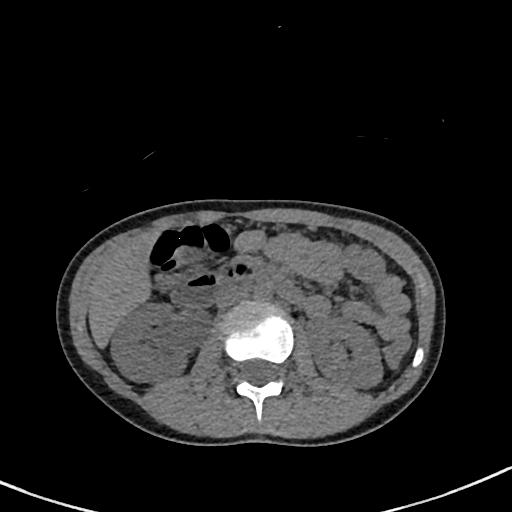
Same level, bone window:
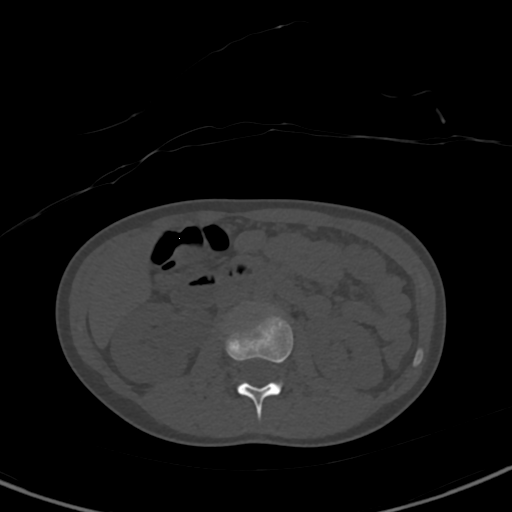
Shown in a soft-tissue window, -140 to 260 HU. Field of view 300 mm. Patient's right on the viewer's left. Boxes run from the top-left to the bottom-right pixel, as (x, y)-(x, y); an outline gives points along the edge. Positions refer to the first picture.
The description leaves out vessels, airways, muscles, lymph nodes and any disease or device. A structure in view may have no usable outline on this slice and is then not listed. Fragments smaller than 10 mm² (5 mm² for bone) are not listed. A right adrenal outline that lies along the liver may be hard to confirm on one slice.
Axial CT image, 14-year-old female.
Structures:
[{"structure": "vertebral canal", "location": ["(240, 358)-(274, 384)"]},
{"structure": "liver", "location": ["outline (155, 228) (162, 230) (153, 241) (147, 257) (151, 294) (118, 322) (102, 349) (92, 337) (88, 317) (90, 297) (98, 272) (120, 243)"]},
{"structure": "gallbladder", "location": ["(182, 250)-(205, 266)"]},
{"structure": "pancreas", "location": ["(230, 254)-(249, 262)"]},
{"structure": "duodenum", "location": ["outline (259, 257) (267, 260) (297, 282) (305, 294) (305, 302) (302, 306) (286, 301) (273, 284) (259, 279) (244, 279) (216, 288) (213, 291) (215, 303) (207, 308) (184, 309) (175, 305) (170, 299) (169, 293) (174, 288) (194, 276) (216, 270) (227, 264) (250, 261)"]},
{"structure": "small bowel", "location": ["outline (256, 229) (264, 230) (269, 238) (298, 232) (312, 242) (330, 240) (340, 243) (344, 274) (331, 296) (333, 302) (368, 302) (371, 296) (367, 285) (382, 279) (388, 272) (399, 276) (405, 281) (401, 293) (411, 302) (405, 316) (410, 328) (398, 337) (385, 340) (370, 323) (342, 315) (309, 317) (305, 311) (307, 297) (324, 291) (319, 283) (297, 276) (257, 250) (234, 250) (234, 239) (240, 233)"]},
{"structure": "large bowel", "location": ["outline (212, 222) (225, 226) (233, 234) (229, 250) (215, 254) (198, 248) (184, 250) (180, 255) (180, 261) (191, 270) (191, 275) (165, 294) (153, 289) (149, 256) (159, 235) (169, 228)", "(343, 244)-(385, 283)", "(382, 335)-(411, 370)"]},
{"structure": "right kidney", "location": ["outline (149, 302) (170, 304) (181, 313) (206, 311) (212, 317) (212, 324) (203, 342) (189, 355) (181, 373) (164, 381) (139, 383) (119, 372) (110, 355) (110, 342) (122, 320)"]},
{"structure": "left kidney", "location": ["outline (322, 316) (345, 318) (368, 331) (381, 353) (383, 378) (379, 383) (369, 388) (356, 388) (331, 379) (318, 369) (306, 337) (305, 325) (309, 320)"]},
{"structure": "bone", "location": ["(226, 316)-(293, 362)", "outline (242, 382) (247, 382) (250, 385) (257, 388) (263, 387) (270, 382) (281, 382) (281, 389) (277, 395) (266, 396) (263, 399) (261, 403) (261, 416) (259, 418) (257, 416) (256, 406) (253, 400) (247, 396) (238, 393) (237, 391) (237, 387)", "(413, 349)-(422, 365)"]},
{"structure": "body surface (skin)", "location": ["outline (203, 199) (331, 203) (379, 214) (409, 231) (431, 257) (441, 280) (445, 301) (445, 330) (439, 360) (429, 381) (412, 402) (390, 421) (365, 435) (321, 446) (179, 443) (148, 433) (109, 408) (79, 378) (60, 343) (56, 301) (64, 272) (83, 245) (111, 224) (150, 208)"]}]